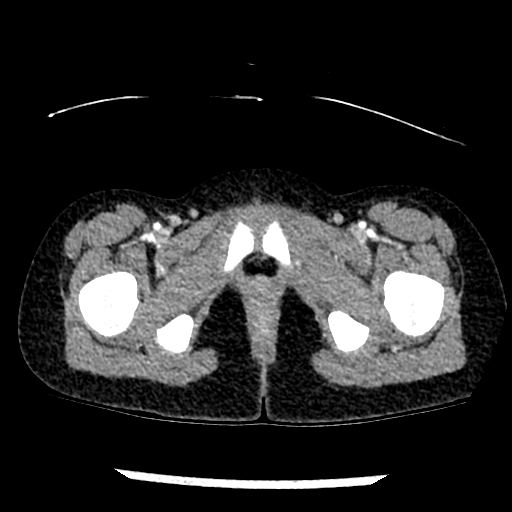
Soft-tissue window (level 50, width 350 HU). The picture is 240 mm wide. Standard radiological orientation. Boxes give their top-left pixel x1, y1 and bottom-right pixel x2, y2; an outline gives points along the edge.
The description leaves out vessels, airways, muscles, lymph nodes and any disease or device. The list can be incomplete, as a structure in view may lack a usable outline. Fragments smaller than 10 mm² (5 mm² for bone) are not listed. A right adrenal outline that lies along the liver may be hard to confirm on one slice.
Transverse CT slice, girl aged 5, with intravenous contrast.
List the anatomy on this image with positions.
Upper right femur: outline [118, 272, 125, 272, 133, 276, 136, 283, 135, 296, 137, 305, 130, 321, 123, 329, 114, 334, 104, 334, 97, 331, 85, 317, 80, 303, 80, 295, 82, 289, 90, 281]
Rectum: x1=253 y1=307 x2=272 y2=336
Upper left femur: outline [396, 272, 429, 278, 438, 283, 442, 289, 440, 312, 432, 326, 422, 333, 411, 334, 400, 329, 393, 322, 384, 304, 386, 279]
Remaining bones: x1=157 y1=314 x2=194 y2=352; outline [239, 222, 249, 228, 250, 233, 253, 236, 253, 249, 247, 253, 231, 269, 225, 270, 224, 266, 227, 258, 230, 239]; x1=262 y1=222 x2=290 y2=264; x1=328 y1=311 x2=369 y2=351
Body surface (skin): outline [251, 168, 292, 172, 335, 192, 375, 185, 418, 186, 442, 195, 465, 214, 493, 258, 506, 299, 491, 353, 466, 395, 436, 409, 376, 421, 310, 427, 266, 421, 213, 425, 177, 422, 83, 404, 55, 391, 33, 372, 24, 358, 18, 337, 20, 299, 36, 250, 64, 209, 88, 194, 108, 189, 133, 189, 174, 196, 219, 174]